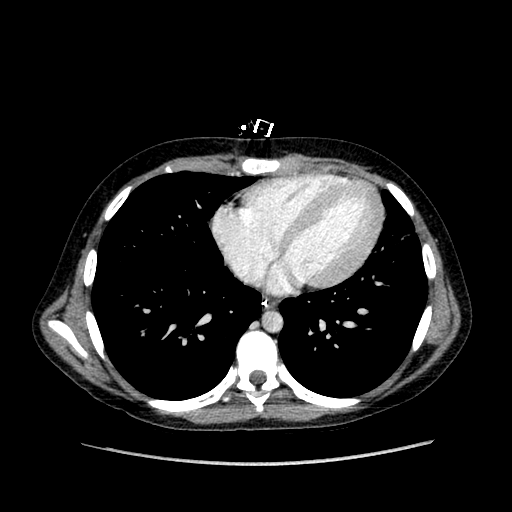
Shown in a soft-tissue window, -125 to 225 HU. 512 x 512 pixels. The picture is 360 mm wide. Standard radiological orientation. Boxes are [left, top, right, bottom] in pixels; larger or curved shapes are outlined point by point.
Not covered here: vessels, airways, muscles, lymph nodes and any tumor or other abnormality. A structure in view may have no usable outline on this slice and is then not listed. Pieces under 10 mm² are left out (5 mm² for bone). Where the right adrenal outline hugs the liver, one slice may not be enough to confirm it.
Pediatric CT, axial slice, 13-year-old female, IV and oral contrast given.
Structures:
[{"structure": "spinal canal", "location": ["[250, 370, 266, 385]"]},
{"structure": "right lung", "location": ["outline 183,171 253,178 249,185 222,201 207,221 207,226 223,264 237,280 260,294 261,308 259,315 237,340 233,359 216,385 193,397 160,399 134,387 113,364 92,307 92,289 100,240 129,195 152,178 with a hole 207,312 212,319 207,324 196,326 199,318 with a hole 171,323 175,323 177,326 166,335 167,327"]},
{"structure": "left lung", "location": ["outline 384,191 395,199 413,225 427,283 425,303 406,354 385,379 356,395 325,395 302,384 284,362 278,346 284,327 280,305 287,298 297,298 341,284 362,271 370,256 384,249 383,245 378,246 388,215 382,200 with a hole 373,273 389,285 375,286 371,282 with a hole 359,307 366,307 370,312 360,316 355,311 with a hole 319,318 326,321 325,332 317,328 with a hole 336,319 352,319 358,327 344,328 335,323"]},
{"structure": "heart", "location": ["outline 304,172 343,174 371,182 383,203 377,239 361,266 333,285 291,294 256,289 237,277 225,262 214,238 212,217 228,198 254,182"]},
{"structure": "esophagus", "location": ["[261, 296, 273, 309]"]},
{"structure": "bones", "location": ["outline 51,321 58,321 65,324 72,331 77,342 86,352 86,355 84,356 79,353 67,339 52,328 49,324 49,322", "[83, 250, 96, 284]", "outline 88,312 93,316 101,337 103,354 102,356 96,350 90,337 86,323 86,314", "outline 126,188 129,188 126,198 117,210 107,219 105,217 105,212 109,205", "outline 252,331 262,332 272,340 276,350 275,364 283,365 303,387 321,396 354,399 356,402 339,408 313,404 298,397 293,389 281,379 278,372 275,374 278,385 270,390 264,390 262,385 267,375 261,369 254,369 248,375 249,382 254,387 252,392 237,386 240,381 237,374 234,381 217,400 199,408 171,412 151,404 156,400 188,400 213,389 227,375 230,368 236,370 238,368 239,342 245,334", "[242, 159, 279, 173]", "[247, 394, 268, 411]", "outline 388,184 392,184 405,195 412,205 413,213 410,214 402,206 390,191 387,185", "outline 428,307 431,308 431,317 426,334 419,346 416,349 414,349 413,340 416,330 418,328 422,315", "[422, 245, 436, 277]"]},
{"structure": "skin surface", "location": ["outline 237,135 250,138 311,136 365,146 401,168 430,200 459,260 471,305 471,326 458,354 422,392 385,411 333,427 180,431 145,423 102,403 66,376 39,348 32,329 34,312 78,214 102,180 130,157 162,142"]}]